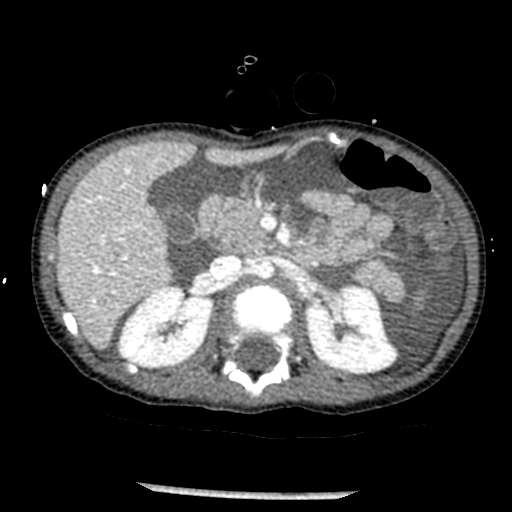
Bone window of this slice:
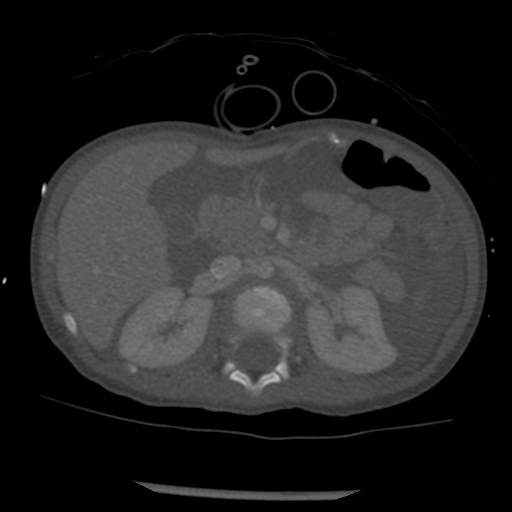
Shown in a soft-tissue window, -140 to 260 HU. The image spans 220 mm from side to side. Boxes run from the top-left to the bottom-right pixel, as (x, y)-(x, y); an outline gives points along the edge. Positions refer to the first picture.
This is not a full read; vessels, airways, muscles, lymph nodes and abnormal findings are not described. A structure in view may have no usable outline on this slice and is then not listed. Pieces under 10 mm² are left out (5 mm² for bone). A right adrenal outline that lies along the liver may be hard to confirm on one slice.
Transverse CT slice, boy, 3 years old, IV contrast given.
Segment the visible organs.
| Label | Position |
|---|---|
| Spinal canal | (236, 338)-(277, 370) |
| Liver | outline (156, 141) (188, 142) (195, 146) (192, 157) (157, 177) (147, 195) (161, 225) (172, 277) (130, 306) (118, 320) (108, 345) (99, 349) (77, 324) (59, 288) (60, 218) (73, 190) (96, 164) (128, 146); (204, 145)-(285, 165) |
| Gallbladder | (162, 206)-(197, 243) |
| Spleen | (413, 288)-(427, 314) |
| Stomach | (325, 132)-(340, 145) |
| Pancreas | (213, 197)-(265, 252) |
| Duodenum | (198, 192)-(221, 238); (290, 247)-(321, 263) |
| Small intestine | outline (307, 189) (338, 192) (355, 202) (368, 205) (374, 213) (383, 213) (391, 218) (394, 226) (389, 235) (379, 242) (377, 254) (390, 260) (401, 277) (405, 294) (400, 302) (387, 301) (373, 289) (357, 282) (354, 273) (359, 261) (339, 266) (322, 263) (320, 243) (331, 219) (300, 200) (300, 194) |
| Large intestine | outline (354, 138) (369, 140) (403, 156) (430, 178) (445, 202) (446, 216) (455, 226) (456, 239) (450, 250) (432, 249) (421, 231) (410, 232) (337, 170) (333, 155); (436, 254)-(451, 271) |
| Right kidney | outline (167, 286) (180, 288) (184, 300) (206, 297) (213, 301) (203, 340) (188, 357) (167, 367) (147, 368) (127, 361) (118, 350) (120, 332) (126, 319) (149, 294) |
| Left kidney | outline (345, 285) (362, 286) (375, 296) (383, 330) (397, 353) (390, 365) (373, 372) (353, 373) (327, 365) (312, 348) (305, 320) (305, 308) (309, 303) (320, 304) (327, 309) (338, 341) (346, 331) (362, 336) (357, 328) (347, 325) (344, 320) (339, 291) |
| Skeleton | (63, 313)-(77, 334); outline (260, 285) (274, 288) (286, 298) (291, 309) (291, 318) (283, 325) (279, 333) (287, 336) (291, 341) (288, 343) (285, 357) (288, 377) (278, 383) (267, 384) (255, 395) (239, 382) (231, 380) (229, 373) (224, 373) (223, 370) (228, 361) (233, 362) (236, 368) (245, 373) (254, 384) (280, 361) (281, 347) (273, 338) (278, 333) (268, 333) (259, 329) (246, 331) (236, 322) (233, 315) (236, 298) (245, 295) (254, 286) |
| Outer skin contour | outline (313, 118) (335, 118) (374, 126) (414, 144) (442, 164) (469, 197) (485, 242) (485, 292) (475, 329) (450, 369) (433, 385) (407, 400) (346, 415) (302, 409) (241, 414) (152, 405) (111, 391) (78, 370) (48, 335) (38, 313) (31, 280) (30, 252) (36, 214) (47, 183) (62, 164) (97, 138) (135, 125) (190, 122) (256, 129) |